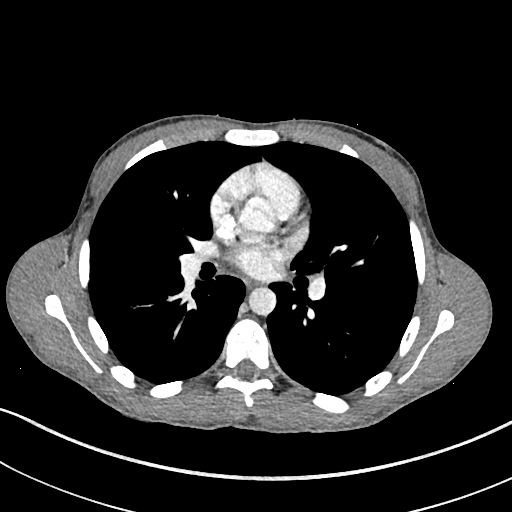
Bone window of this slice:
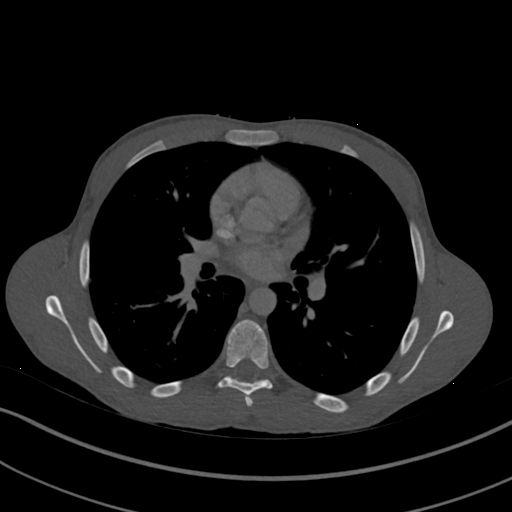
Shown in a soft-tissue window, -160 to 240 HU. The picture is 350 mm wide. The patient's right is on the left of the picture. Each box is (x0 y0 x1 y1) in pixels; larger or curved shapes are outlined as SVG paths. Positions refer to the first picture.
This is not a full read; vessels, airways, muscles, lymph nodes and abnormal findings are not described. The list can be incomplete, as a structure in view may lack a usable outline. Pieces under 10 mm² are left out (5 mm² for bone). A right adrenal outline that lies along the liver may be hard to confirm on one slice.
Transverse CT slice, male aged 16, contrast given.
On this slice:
[{"structure": "right lung", "location": ["outline M197 142L248 146L254 149L257 160L232 171L211 194L210 236L197 239L186 233L183 235L192 248L177 257L183 288L165 299L166 302L178 300L179 307L185 305L172 341L176 342L186 314L198 310L192 291L196 283L203 280L200 271L204 263L213 265V280L217 276L238 278L243 283L245 294L218 356L206 369L184 379L155 383L137 375L117 357L96 318L88 287L90 233L102 203L129 168L155 152Z with a hole M143 303H153L154 305L147 308H132L136 304Z"]},
{"structure": "heart", "location": ["outline M257 162H268L292 177L304 191L310 206L307 239L289 262L287 274L278 280L247 278L224 263L218 253L210 215L212 196L222 182L235 171Z"]},
{"structure": "spinal canal", "location": ["(235 360 257 379)"]},
{"structure": "esophagus", "location": ["(246 281 266 291)"]},
{"structure": "left lung", "location": ["outline M280 142L319 146L361 161L387 185L409 226L417 287L407 326L392 357L379 372L358 387L337 395L316 391L293 379L280 366L270 343L266 319L277 302L270 286L275 282H287L293 290L296 289L293 281L297 274L291 264L308 241L313 211L310 198L301 184L287 171L258 154L261 146Z with a hole M342 243L348 247L331 255L333 246Z with a hole M362 258L364 262L361 265L352 264Z with a hole M322 268L326 293L321 300L311 301L307 297L305 276Z with a hole M307 305L316 316L304 326L302 322Z"]},
{"structure": "skeleton", "location": ["outline M49 295H56L59 298L65 317L77 340L91 360L101 370V372L96 371L78 349L72 339L70 331L67 326L60 319L50 315L46 311L45 299Z", "(79 241 89 286)", "outline M90 317L95 320L105 336L107 341L106 352H103L98 347L92 337L88 326V319Z", "(111 366 134 387)", "outline M159 140H161L165 146L164 149H159L148 153L128 167H126L127 163L137 153Z", "(150 381 181 398)", "outline M228 375L239 381L250 383L256 380L267 379L270 381L272 386L269 389L260 388L253 391L249 396L253 402L250 406H248L245 402L244 394L238 389L232 387L221 388L217 386L218 382Z", "(226 129 277 144)", "(226 320 268 369)", "(313 393 348 413)", "(341 145 357 156)", "(365 372 391 395)", "outline M443 310H448L452 313L454 318L452 326L449 329L439 333L428 344L416 368L401 383H399L398 380L410 369L422 348L430 340L435 331L439 315Z", "outline M415 317L419 319L418 331L409 349L403 355H401L400 345L402 338L409 323Z", "outline M411 222L415 225L419 232L424 250L425 271L423 281L421 282L418 277L414 249L412 245L410 229Z"]},
{"structure": "outer skin contour", "location": ["outline M188 114H210L244 122H335L365 132L398 152L417 176L437 239L480 277L489 294V330L471 360L447 383L377 423L356 431L327 433H263L236 426L195 429L141 421L116 411L42 362L23 339L8 311L6 287L12 268L28 249L60 232L72 221L94 166L116 141L155 120Z"]}]